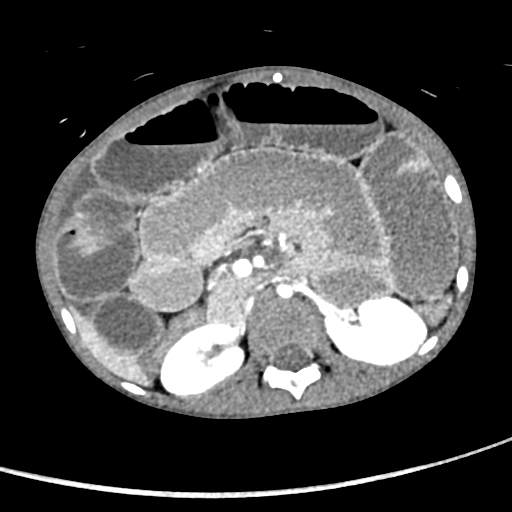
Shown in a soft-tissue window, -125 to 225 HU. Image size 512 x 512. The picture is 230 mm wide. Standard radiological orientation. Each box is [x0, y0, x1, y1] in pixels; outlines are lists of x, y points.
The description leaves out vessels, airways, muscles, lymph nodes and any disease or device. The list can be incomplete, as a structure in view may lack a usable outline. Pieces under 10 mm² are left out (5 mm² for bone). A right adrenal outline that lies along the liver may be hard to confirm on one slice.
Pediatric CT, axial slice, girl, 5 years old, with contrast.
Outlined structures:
- Spinal canal: [274, 345, 307, 369]
- Liver: outline 71,306 75,308 83,317 95,338 103,346 116,354 132,359 138,365 148,382 146,385 132,381 117,374 103,364 90,351 78,329 71,310
- Pancreas: [229, 277, 259, 295]
- Duodenum: [206, 281, 241, 323]
- Small intestine: outline 240,81 309,83 343,90 375,108 386,131 400,132 417,144 428,157 453,211 457,232 457,260 453,276 440,292 425,299 414,300 386,293 353,306 342,306 326,299 305,276 281,270 300,248 285,233 272,231 266,215 243,231 218,258 202,268 203,286 199,295 183,309 161,315 163,329 148,348 137,355 115,351 98,337 85,316 84,306 67,297 58,284 53,262 57,231 71,213 74,201 96,185 90,167 95,156 110,140 198,93
- Large intestine: outline 199,305 204,307 203,320 199,324 183,333 168,347 160,360 154,378 151,380 142,368 138,358 160,339 166,326 173,318 182,312; outline 448,291 451,291 453,293 451,303 441,321 435,327 432,327 417,312 413,305 433,302
- Right kidney: outline 207,324 229,326 234,329 235,337 227,343 214,344 203,354 207,358 213,358 228,346 237,346 243,351 241,364 205,391 177,394 167,390 160,380 162,363 167,353 187,333
- Left kidney: outline 384,297 401,302 420,317 426,328 426,336 422,343 408,356 389,364 362,361 345,354 333,341 324,319 334,316 344,323 359,325 359,306 369,300
- Skeleton: [61, 309, 75, 332]; [122, 382, 144, 394]; outline 312,364 315,364 317,366 320,376 304,388 299,398 296,398 287,389 272,387 268,381 264,379 264,372 266,368 269,366 272,366 278,370 297,372; [419, 336, 437, 354]; [445, 176, 461, 202]; [457, 267, 467, 290]
- Outer skin contour: outline 273,66 311,70 379,94 412,112 447,145 467,184 475,220 476,263 467,310 450,340 426,365 393,387 355,403 251,419 200,418 145,405 94,375 74,354 58,329 44,297 36,266 36,231 44,203 55,181 76,154 142,102 195,80